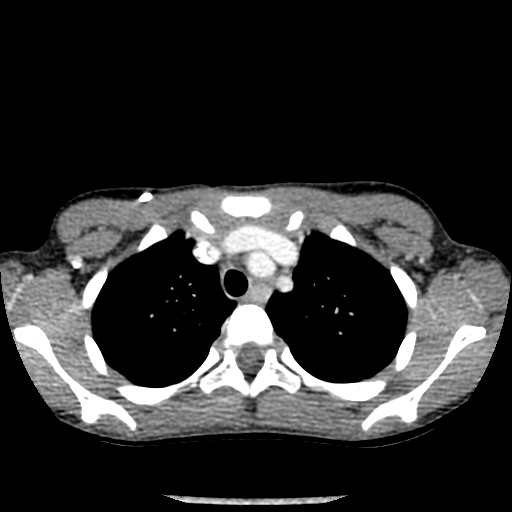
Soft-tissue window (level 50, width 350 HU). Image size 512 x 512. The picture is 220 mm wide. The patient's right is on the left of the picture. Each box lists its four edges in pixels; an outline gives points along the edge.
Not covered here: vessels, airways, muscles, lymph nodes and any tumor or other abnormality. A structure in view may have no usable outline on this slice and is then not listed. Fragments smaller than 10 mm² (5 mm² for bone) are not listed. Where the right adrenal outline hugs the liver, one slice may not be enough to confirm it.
CT, axial slice, male aged 5, with intravenous and oral contrast.
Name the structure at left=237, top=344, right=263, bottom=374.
Spinal canal.
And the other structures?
Right lung: outline (176, 232) (181, 232) (185, 240) (192, 242) (190, 253) (200, 264) (217, 270) (224, 295) (235, 304) (221, 323) (205, 358) (192, 373) (181, 381) (160, 387) (140, 385) (104, 358) (94, 337) (92, 313) (108, 276) (119, 265)
Esophagus: left=247, top=282, right=270, bottom=302
Left lung: outline (317, 232) (375, 261) (387, 271) (403, 300) (406, 317) (401, 341) (390, 361) (369, 377) (341, 382) (316, 377) (296, 360) (266, 311) (275, 293) (286, 294) (293, 290) (294, 270) (304, 242)
Bones: outline (27, 325) (36, 326) (45, 334) (57, 362) (74, 381) (90, 393) (121, 406) (133, 420) (135, 427) (132, 429) (118, 416) (107, 412) (99, 413) (92, 422) (85, 421) (82, 418) (81, 403) (70, 385) (35, 348) (18, 341) (16, 338) (14, 330); left=83, top=271, right=106, bottom=307; left=85, top=336, right=105, bottom=373; left=120, top=385, right=175, bottom=404; left=139, top=225, right=166, bottom=249; outline (212, 347) (217, 351) (218, 359) (216, 362) (199, 374) (193, 380) (187, 381) (205, 361); left=192, top=211, right=214, bottom=233; outline (226, 350) (230, 350) (234, 355) (236, 365) (243, 376) (243, 381) (246, 385) (247, 391) (243, 392) (231, 385) (221, 385) (215, 387) (207, 393) (200, 387) (200, 381) (202, 378) (222, 363) (224, 360) (224, 352); left=222, top=196, right=270, bottom=217; left=225, top=304, right=272, bottom=346; outline (272, 349) (275, 351) (277, 362) (289, 372) (299, 378) (299, 386) (293, 392) (290, 392) (280, 385) (270, 384) (257, 393) (253, 394) (251, 392) (252, 385) (259, 371) (264, 365) (265, 355) (269, 350); outline (286, 347) (288, 348) (293, 359) (302, 369) (322, 382) (330, 384) (348, 384) (379, 381) (383, 385) (382, 388) (370, 398) (360, 401) (344, 399) (322, 384) (314, 384) (309, 386) (304, 382) (303, 377) (298, 372) (282, 360) (281, 356); left=287, top=211, right=302, bottom=230; left=330, top=225, right=355, bottom=244; outline (463, 325) (482, 327) (485, 330) (485, 334) (482, 338) (464, 346) (423, 392) (417, 401) (415, 418) (410, 422) (407, 422) (397, 413) (389, 414) (374, 421) (364, 429) (362, 423) (376, 408) (408, 394) (421, 385) (436, 370) (445, 358) (450, 342); left=391, top=267, right=416, bottom=306; left=396, top=332, right=415, bottom=369
Skin surface: outline (348, 180) (380, 181) (409, 190) (431, 208) (454, 237) (491, 253) (510, 269) (510, 305) (493, 350) (474, 388) (455, 409) (413, 431) (366, 441) (236, 434) (127, 442) (81, 431) (62, 420) (50, 407) (24, 364) (1, 305) (0, 256) (3, 251) (37, 244) (65, 203) (85, 192) (120, 186)